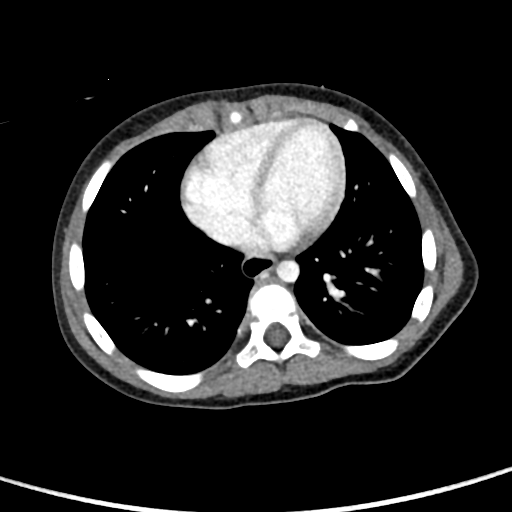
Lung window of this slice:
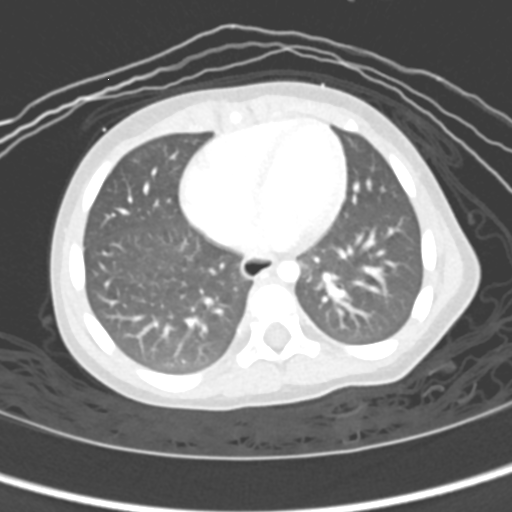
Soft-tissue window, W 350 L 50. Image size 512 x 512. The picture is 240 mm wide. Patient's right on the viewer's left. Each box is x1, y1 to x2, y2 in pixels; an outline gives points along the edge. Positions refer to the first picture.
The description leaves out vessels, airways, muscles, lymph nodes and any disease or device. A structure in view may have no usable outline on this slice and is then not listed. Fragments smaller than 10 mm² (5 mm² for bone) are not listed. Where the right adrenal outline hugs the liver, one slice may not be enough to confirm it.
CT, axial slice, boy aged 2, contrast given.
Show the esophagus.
At x1=242 y1=254 x2=277 y2=277.
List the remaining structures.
- Right lung: outline [205, 131, 213, 136, 187, 164, 179, 183, 179, 203, 195, 228, 215, 243, 241, 255, 241, 272, 252, 284, 245, 310, 225, 352, 197, 371, 165, 373, 127, 356, 94, 315, 85, 288, 84, 228, 104, 180, 122, 156, 159, 136]
- Heart: outline [299, 117, 313, 118, 328, 126, 344, 159, 343, 198, 330, 222, 314, 239, 288, 253, 241, 250, 212, 238, 187, 216, 181, 201, 182, 180, 192, 160, 210, 142, 235, 130]
- Spinal canal: x1=263 y1=323 x2=288 y2=348
- Left lung: outline [335, 127, 362, 136, 385, 159, 407, 195, 419, 225, 421, 286, 409, 316, 392, 335, 371, 343, 346, 343, 331, 337, 302, 308, 295, 291, 306, 266, 299, 256, 329, 230, 346, 198, 346, 156] with a hole [372, 232, 375, 243, 364, 249, 362, 246] with a hole [349, 245, 354, 252, 342, 259, 337, 249, 344, 250] with a hole [364, 265, 381, 267, 384, 283, 382, 285, 366, 274, 361, 268] with a hole [324, 271, 338, 276, 336, 284, 348, 293, 350, 304, 363, 311, 365, 317, 351, 314, 330, 299, 321, 301, 326, 292, 317, 286] with a hole [356, 279, 375, 286, 379, 291, 376, 293, 356, 286, 353, 283]
- Bones: x1=69 y1=244 x2=83 y2=289; outline [105, 163, 108, 163, 109, 167, 93, 200, 89, 206, 86, 209, 84, 209, 83, 196, 86, 188, 94, 174]; outline [85, 314, 92, 316, 102, 327, 111, 340, 113, 348, 110, 353, 103, 350, 93, 338, 84, 321]; outline [139, 370, 173, 376, 199, 375, 199, 381, 196, 385, 189, 389, 184, 391, 172, 392, 163, 390, 147, 382, 139, 375]; outline [273, 284, 282, 287, 289, 293, 294, 303, 294, 310, 288, 315, 297, 316, 302, 335, 307, 340, 316, 342, 319, 345, 319, 350, 313, 357, 298, 352, 285, 358, 258, 358, 248, 366, 242, 367, 237, 361, 237, 356, 250, 341, 252, 334, 250, 325, 259, 321, 259, 318, 252, 313, 250, 301, 261, 288] with a hole [272, 321, 282, 323, 292, 336, 279, 356, 262, 339, 264, 330]; x1=345 y1=120 x2=356 y2=129; x1=347 y1=340 x2=396 y2=359; outline [391, 155, 393, 155, 399, 160, 410, 175, 415, 188, 414, 195, 410, 195, 402, 185, 391, 164]; x1=412 y1=286 x2=432 y2=320; x1=422 y1=230 x2=436 y2=269
- Skin surface: outline [270, 82, 297, 82, 336, 90, 378, 112, 403, 135, 431, 173, 473, 253, 477, 265, 473, 294, 433, 346, 408, 371, 390, 381, 341, 387, 298, 401, 229, 409, 170, 407, 125, 395, 93, 375, 74, 356, 56, 317, 52, 293, 52, 244, 72, 179, 88, 153, 113, 128, 149, 106, 192, 92]